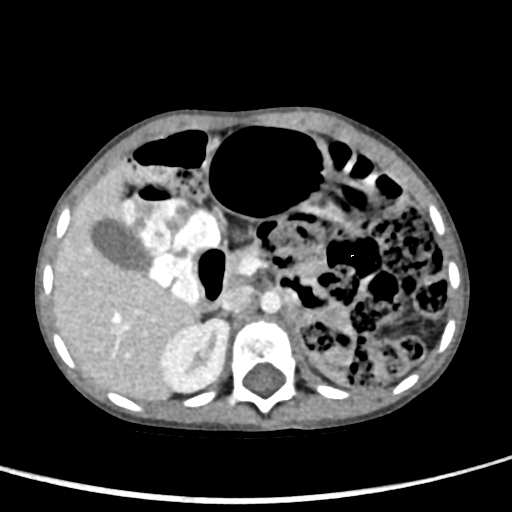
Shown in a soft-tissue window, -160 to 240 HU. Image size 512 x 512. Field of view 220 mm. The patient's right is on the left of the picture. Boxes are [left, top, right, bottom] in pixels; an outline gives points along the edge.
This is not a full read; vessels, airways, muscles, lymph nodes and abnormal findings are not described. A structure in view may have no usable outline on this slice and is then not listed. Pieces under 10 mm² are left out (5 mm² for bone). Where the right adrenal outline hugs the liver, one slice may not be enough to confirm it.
Pediatric CT, axial slice, male, 3 years old, contrast given.
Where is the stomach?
Outline 252,123 290,126 315,136 322,148 327,170 368,192 371,200 368,214 362,219 349,221 316,207 300,206 272,217 252,220 222,208 207,188 208,160 221,137.
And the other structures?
Liver: outline 115,166 120,169 123,180 118,201 120,217 103,215 91,223 87,231 91,248 111,266 160,287 194,316 193,321 174,331 161,346 159,369 172,392 161,399 141,399 93,381 70,352 55,314 55,271 61,242 80,203
Gallbladder: [90, 218, 152, 274]
Large bowel: outline 182,128 200,128 210,133 204,168 207,190 204,204 213,214 220,232 218,243 202,247 193,257 192,269 198,296 192,309 148,276 154,264 153,255 139,234 123,221 120,207 126,187 120,165 122,159 144,140; outline 331,138 344,140 362,151 405,189 427,219 443,250 447,267 449,295 443,314 420,315 411,303 402,316 378,332 383,340 416,335 425,343 426,355 409,373 376,389 356,389 347,385 346,373 352,353 349,347 313,356 306,352 297,333 299,326 315,320 344,334 353,331 345,308 315,281 324,261 317,255 310,255 275,271 266,261 253,234 258,223 301,208 314,209 345,223 358,223 369,217 373,210 370,190 337,176 328,165 325,141
Right kidney: outline 215,318 222,319 228,326 225,356 219,375 212,383 196,391 181,392 172,388 164,377 161,364 166,343 183,328
Duodenum: [194, 246, 228, 312]; [229, 224, 246, 244]; [276, 271, 328, 314]
Pancreas: [230, 245, 256, 275]
Vertebral canal: [246, 365, 279, 391]
Small bowel: outline 332,299 344,310 347,315 351,327 350,330 347,332 342,331 322,319 311,319 304,321 294,329 291,329 286,325 280,314 282,306 286,302 288,302 308,316 320,316 328,310 330,306 330,301; [295, 257, 321, 278]; [323, 349, 349, 386]
Left adrenal: [309, 358, 325, 371]
Bone: [43, 266, 52, 293]; [54, 335, 73, 367]; [57, 209, 70, 237]; [108, 393, 140, 410]; [184, 392, 214, 406]; outline 260,321 273,323 285,333 289,342 290,355 294,361 292,378 294,393 288,399 277,401 267,411 262,411 252,401 236,399 231,402 235,387 232,363 236,337 247,325 with a hole 259,361 271,362 287,378 286,383 267,399 253,394 241,384 241,379 246,372; [318, 385, 347, 398]; [394, 375, 417, 393]; [430, 206, 444, 233]; [440, 321, 454, 351]; [449, 262, 459, 287]
Body surface (skin): outline 286,107 330,110 376,130 406,153 438,192 459,236 468,273 467,316 451,360 430,386 401,407 368,421 335,428 271,432 188,431 139,425 105,412 64,376 46,346 36,316 36,261 57,201 104,145 147,118 177,110 249,112